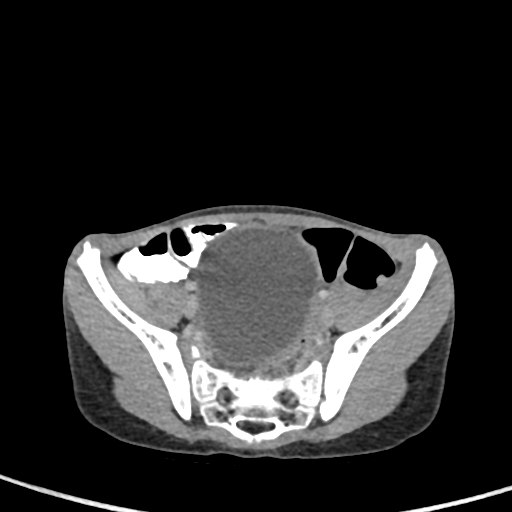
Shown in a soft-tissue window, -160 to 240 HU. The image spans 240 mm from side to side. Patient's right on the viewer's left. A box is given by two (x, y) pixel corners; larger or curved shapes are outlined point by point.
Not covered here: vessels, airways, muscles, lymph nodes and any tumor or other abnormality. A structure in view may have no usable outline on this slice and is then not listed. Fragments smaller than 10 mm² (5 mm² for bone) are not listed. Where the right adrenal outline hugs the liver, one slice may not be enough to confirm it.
Axial CT image, male aged 7, with contrast.
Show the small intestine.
Outline (204, 222) (233, 222) (237, 223) (237, 225) (214, 238) (203, 250) (199, 257) (197, 266) (190, 267) (180, 262) (172, 255) (169, 231) (174, 226); about 3.9 cm² on this slice.
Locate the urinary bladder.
Outline (250, 225) (276, 226) (293, 231) (313, 255) (317, 266) (317, 285) (305, 326) (286, 350) (258, 363) (230, 365) (218, 357) (202, 330) (197, 276) (200, 260) (215, 239) (232, 229); about 30.2 cm² on this slice.
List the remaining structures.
Large intestine: (118, 230)-(189, 283); outline (317, 297) (320, 300) (320, 306) (311, 341) (296, 355) (275, 369) (269, 371) (261, 369) (259, 367) (261, 364) (280, 356) (295, 344) (307, 326); outline (306, 226) (341, 226) (372, 240) (394, 259) (395, 273) (385, 284) (371, 291) (354, 289) (340, 280) (330, 285) (322, 283) (314, 253) (300, 234) (300, 230); about 16.6 cm² on this slice
Skeleton: outline (86, 242) (92, 248) (99, 250) (102, 271) (120, 300) (149, 324) (176, 336) (175, 345) (189, 382) (188, 419) (181, 416) (175, 408) (163, 378) (142, 341) (114, 316) (94, 293) (77, 262); (192, 348)-(197, 355); outline (198, 360) (245, 381) (251, 378) (285, 380) (317, 361) (321, 365) (319, 400) (304, 427) (284, 431) (272, 439) (257, 441) (254, 438) (249, 442) (224, 427) (205, 423) (192, 388) (192, 369) with a hole (222, 386) (226, 386) (234, 396) (226, 408) (213, 400) with a hole (284, 388) (292, 391) (299, 401) (292, 410) (273, 399) with a hole (240, 419) (258, 420) (265, 424) (273, 422) (276, 427) (270, 432) (252, 436) (235, 426); outline (425, 243) (433, 251) (436, 263) (420, 298) (401, 320) (372, 344) (356, 370) (338, 410) (324, 420) (319, 410) (321, 403) (326, 399) (324, 392) (326, 369) (336, 341) (342, 335) (375, 319) (400, 296) (412, 276) (416, 251)
Outer skin contour: outline (241, 204) (302, 208) (352, 228) (420, 234) (438, 244) (451, 270) (455, 316) (441, 402) (434, 418) (422, 431) (395, 447) (362, 455) (324, 459) (252, 459) (187, 455) (140, 447) (108, 435) (84, 417) (72, 388) (62, 310) (64, 271) (73, 249) (93, 234) (155, 227) (193, 212)